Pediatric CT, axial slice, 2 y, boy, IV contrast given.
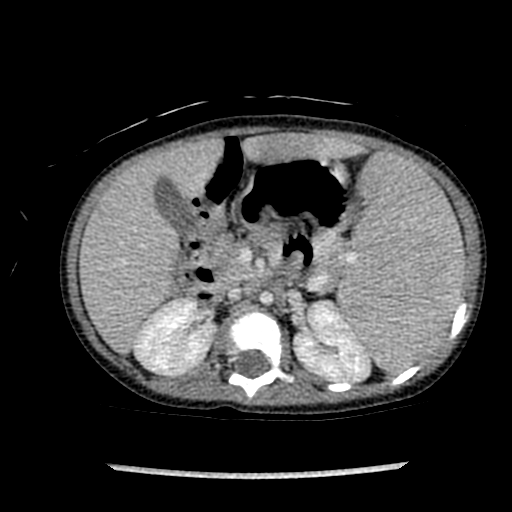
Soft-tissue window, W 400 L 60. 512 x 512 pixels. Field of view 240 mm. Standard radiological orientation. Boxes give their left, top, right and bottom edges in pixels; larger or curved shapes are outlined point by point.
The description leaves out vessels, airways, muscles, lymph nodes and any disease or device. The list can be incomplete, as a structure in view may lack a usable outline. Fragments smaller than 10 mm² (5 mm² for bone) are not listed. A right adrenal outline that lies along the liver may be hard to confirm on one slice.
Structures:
The spinal canal is at left=236, top=350, right=267, bottom=377. The liver is at outline (211, 138) (223, 140) (223, 146) (211, 174) (199, 189) (186, 192) (166, 171) (156, 173) (151, 179) (151, 207) (177, 240) (171, 285) (167, 298) (137, 327) (128, 353) (119, 353) (96, 328) (82, 292) (80, 252) (91, 215) (111, 183) (132, 165) (174, 148); outline (272, 133) (328, 136) (352, 142) (365, 148) (366, 151) (335, 158) (299, 155) (268, 160) (253, 161) (250, 159) (244, 149) (244, 140) (253, 136). The gallbladder is at left=151, top=174, right=196, bottom=236. The spleen is at outline (379, 151) (411, 160) (434, 179) (453, 211) (463, 244) (462, 284) (447, 331) (421, 359) (394, 373) (384, 370) (368, 352) (347, 320) (337, 297) (338, 284) (354, 259) (352, 234) (363, 207) (356, 184) (358, 163). The stomach is at outline (302, 158) (323, 160) (343, 178) (353, 206) (349, 225) (340, 231) (324, 231) (303, 218) (272, 218) (261, 227) (245, 227) (238, 218) (236, 204) (251, 173) (266, 163). Pancreas: left=218, top=242, right=249, bottom=279. Duodenum: left=190, top=248, right=224, bottom=306. Small intestine: outline (272, 222) (301, 222) (315, 232) (339, 236) (344, 243) (344, 252) (339, 263) (334, 268) (311, 275) (301, 287) (274, 287) (265, 277) (266, 256) (254, 250) (245, 237) (246, 233) (261, 230). The large intestine is at outline (227, 135) (235, 135) (240, 139) (245, 167) (239, 183) (226, 203) (225, 236) (218, 245) (203, 246) (194, 254) (187, 270) (186, 293) (183, 296) (175, 296) (172, 290) (182, 241) (193, 237) (199, 229) (199, 219) (191, 198) (214, 173) (224, 153). Right kidney at outline (179, 298) (188, 298) (195, 303) (195, 316) (199, 320) (215, 323) (215, 335) (206, 355) (193, 369) (178, 376) (158, 375) (142, 367) (136, 360) (133, 354) (134, 341) (140, 327) (154, 311). Left kidney: outline (318, 300) (328, 300) (337, 307) (368, 355) (371, 371) (364, 381) (358, 383) (330, 381) (312, 373) (297, 360) (293, 349) (293, 336) (299, 331) (308, 329) (306, 322) (308, 308). Bones at outline (273, 369) (280, 371) (286, 376) (292, 377) (292, 381) (289, 381) (283, 377) (276, 376) (270, 383) (260, 386) (250, 397) (240, 385) (230, 383) (229, 381) (230, 377) (234, 373) (246, 378) (254, 379); left=232, top=312, right=281, bottom=364; left=329, top=383, right=350, bottom=391; left=393, top=367, right=418, bottom=384; left=451, top=304, right=466, bottom=337. Skin surface: outline (271, 113) (343, 118) (386, 130) (439, 158) (471, 196) (481, 219) (486, 245) (485, 283) (479, 313) (456, 360) (421, 393) (376, 407) (319, 415) (266, 415) (225, 409) (174, 408) (149, 401) (122, 385) (93, 359) (76, 335) (62, 299) (60, 252) (72, 211) (97, 174) (129, 150) (186, 126) (221, 117).